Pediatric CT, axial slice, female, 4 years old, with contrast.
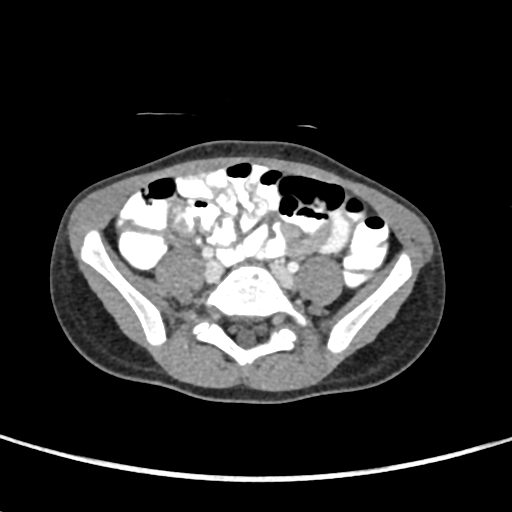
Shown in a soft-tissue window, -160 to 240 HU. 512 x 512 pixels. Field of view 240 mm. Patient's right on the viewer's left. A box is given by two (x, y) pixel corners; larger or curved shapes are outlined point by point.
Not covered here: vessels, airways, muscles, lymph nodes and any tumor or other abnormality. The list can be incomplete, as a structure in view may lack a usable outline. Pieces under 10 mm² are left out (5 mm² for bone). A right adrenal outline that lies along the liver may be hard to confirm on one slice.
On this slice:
| Organ or tissue | Where |
|---|---|
| Large intestine | outline (161, 176) (173, 179) (178, 196) (169, 225) (170, 244) (151, 269) (141, 270) (120, 254) (115, 220) (120, 208) (133, 192); outline (351, 194) (362, 199) (365, 210) (369, 215) (380, 214) (387, 222) (389, 230) (383, 260) (368, 279) (355, 287) (347, 286) (343, 272) (343, 260) (351, 245) (354, 225) (344, 211) (346, 198) |
| Small intestine | outline (236, 161) (256, 162) (341, 184) (345, 190) (342, 210) (352, 225) (347, 249) (336, 256) (312, 253) (301, 261) (281, 257) (263, 262) (249, 257) (225, 267) (216, 258) (212, 246) (172, 245) (171, 223) (180, 201) (174, 179) (217, 170) |
| Bones | outline (91, 231) (97, 232) (105, 252) (122, 277) (159, 312) (165, 334) (165, 339) (161, 343) (152, 344) (148, 341) (142, 324) (128, 301) (108, 279) (82, 259) (81, 250) (84, 240); outline (202, 322) (218, 326) (237, 346) (244, 350) (250, 350) (267, 344) (271, 340) (274, 333) (277, 333) (281, 329) (285, 328) (294, 334) (295, 339) (292, 341) (293, 346) (290, 349) (282, 349) (260, 355) (250, 363) (246, 362) (242, 365) (215, 344) (201, 340) (197, 337) (194, 333) (194, 328); outline (243, 266) (264, 269) (273, 278) (283, 295) (293, 309) (304, 319) (305, 323) (299, 322) (295, 316) (286, 311) (276, 311) (268, 315) (228, 314) (215, 305) (209, 304) (208, 298) (217, 287) (234, 270); outline (403, 254) (408, 257) (410, 262) (410, 276) (371, 314) (342, 350) (338, 352) (332, 351) (328, 347) (328, 342) (335, 325) (367, 299) (384, 282) |
| Skin surface | outline (216, 140) (283, 141) (306, 146) (385, 186) (425, 216) (441, 250) (444, 304) (433, 337) (408, 367) (387, 381) (356, 391) (276, 404) (231, 403) (200, 399) (116, 377) (96, 367) (77, 351) (57, 319) (49, 282) (52, 249) (66, 209) (76, 196) (96, 182) (183, 148) |